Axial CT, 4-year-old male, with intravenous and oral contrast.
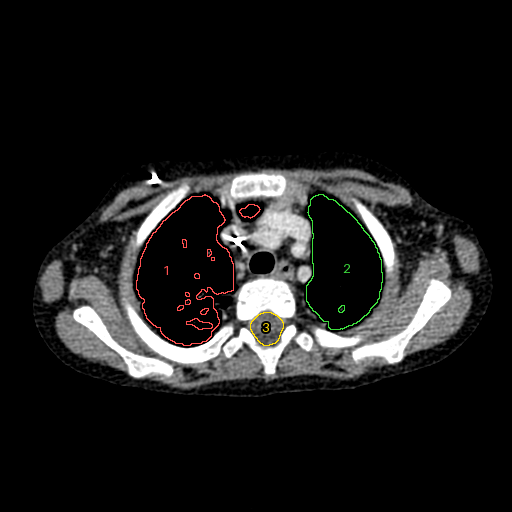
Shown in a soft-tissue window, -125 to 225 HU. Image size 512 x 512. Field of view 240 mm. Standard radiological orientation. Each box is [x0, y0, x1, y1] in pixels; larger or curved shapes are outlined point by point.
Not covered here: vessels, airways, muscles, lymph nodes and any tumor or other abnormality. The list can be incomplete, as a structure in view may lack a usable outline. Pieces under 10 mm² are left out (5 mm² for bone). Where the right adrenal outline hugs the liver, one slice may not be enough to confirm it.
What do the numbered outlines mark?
1: right lung
2: left lung
3: spinal canal
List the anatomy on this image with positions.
- Right lung: outline 204,194 218,204 225,219 217,228 216,239 227,249 233,263 233,290 218,294 209,287 206,292 201,290 196,297 213,298 219,323 206,341 183,345 165,337 160,328 146,318 142,308 144,300 138,294 136,280 140,258 152,233 185,200 with a hole 195,318 212,326 199,329 186,323; [239, 204, 260, 218]
- Spinal canal: [250, 312, 283, 345]
- Esophagus: [277, 260, 293, 277]
- Left lung: outline 318,194 335,200 357,220 374,242 381,259 382,282 377,302 359,321 342,329 330,329 328,322 323,321 306,301 306,285 313,275 312,221 307,212 310,199
- Skeleton: outline 82,307 89,307 96,313 105,326 110,337 120,347 132,354 159,360 170,366 172,372 169,375 154,371 140,376 132,375 125,359 116,350 105,343 88,327 74,318 74,312; outline 129,307 155,335 168,344 180,348 194,348 205,344 224,328 230,327 231,332 220,345 219,351 216,355 200,362 184,363 160,354 143,340 132,324 128,312; outline 180,189 185,190 182,197 155,224 139,243 137,241 137,235 146,219 163,200; outline 291,325 295,328 295,333 283,347 277,358 273,368 274,371 272,373 266,372 266,367 262,362 261,358 251,347 250,344 245,341 242,341 240,346 228,357 224,351 224,347 232,339 237,338 240,335 240,331 243,328 246,329 253,336 255,342 254,344 256,346 262,350 273,349 282,342 282,334 285,329; [231, 174, 285, 196]; [237, 279, 294, 319]; [297, 334, 312, 350]; outline 318,329 324,330 341,338 358,338 358,340 351,345 345,345 340,347 322,345 316,334 316,331; outline 432,280 441,282 450,291 450,296 447,301 431,315 424,325 409,338 403,348 401,358 392,362 382,355 367,355 354,359 353,352 357,349 367,345 384,342 400,334 408,327; outline 358,204 361,205 379,223 387,234 393,250 393,263 390,266 390,268 385,261 383,253 376,239 365,222 357,206
- Outer skin contour: outline 311,151 343,151 373,159 400,175 429,202 471,227 489,263 491,295 476,328 451,354 427,367 360,387 230,397 163,393 109,383 76,371 50,350 40,335 33,314 33,291 40,265 49,250 91,212 121,176 134,168 161,160 205,160